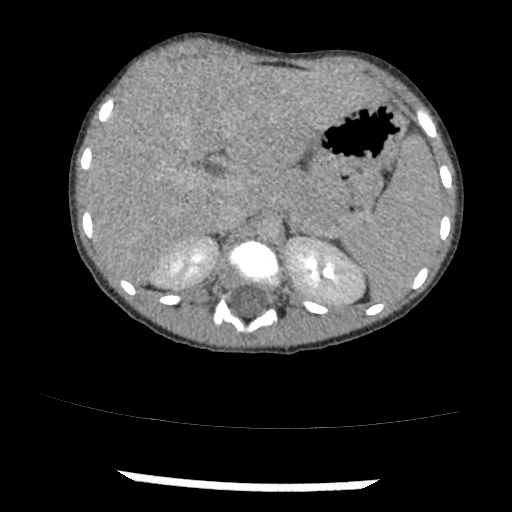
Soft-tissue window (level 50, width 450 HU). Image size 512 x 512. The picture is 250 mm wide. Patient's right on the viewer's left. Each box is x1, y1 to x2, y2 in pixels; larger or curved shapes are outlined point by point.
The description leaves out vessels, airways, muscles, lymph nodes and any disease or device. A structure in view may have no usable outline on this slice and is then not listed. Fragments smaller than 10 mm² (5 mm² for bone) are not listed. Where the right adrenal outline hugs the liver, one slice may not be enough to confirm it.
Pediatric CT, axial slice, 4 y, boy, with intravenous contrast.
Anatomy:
[{"structure": "spinal canal", "location": ["outline [243, 284, 252, 284, 258, 286, 263, 291, 265, 296, 264, 307, 259, 313, 252, 317, 244, 317, 235, 312, 230, 307, 230, 295, 235, 289]"]},
{"structure": "liver", "location": ["outline [191, 59, 288, 70, 365, 74, 377, 82, 385, 96, 339, 115, 316, 131, 294, 163, 273, 182, 272, 206, 232, 227, 174, 243, 155, 261, 149, 280, 133, 282, 112, 271, 96, 250, 90, 203, 94, 148, 122, 99, 145, 74, 162, 64]"]},
{"structure": "spleen", "location": ["outline [414, 133, 419, 133, 425, 140, 439, 180, 441, 211, 437, 240, 429, 261, 414, 276, 406, 294, 395, 301, 377, 303, 370, 298, 367, 273, 343, 245, 341, 238, 360, 224, 371, 221, 392, 179, 404, 141]"]},
{"structure": "stomach", "location": ["outline [374, 103, 393, 106, 405, 123, 403, 140, 393, 161, 388, 164, 358, 165, 324, 158, 311, 152, 314, 140, 324, 128, 346, 114]"]},
{"structure": "pancreas", "location": ["outline [294, 167, 301, 170, 339, 202, 344, 214, 337, 223, 321, 231, 300, 231, 275, 206, 273, 202, 274, 185, 283, 173]"]},
{"structure": "small intestine", "location": ["outline [314, 158, 349, 166, 376, 168, 383, 178, 383, 186, 372, 207, 357, 213, 347, 213, 338, 197, 321, 186, 310, 175, 310, 163]"]},
{"structure": "right kidney", "location": ["outline [196, 237, 209, 237, 218, 244, 219, 254, 212, 272, 204, 280, 191, 287, 166, 289, 157, 286, 152, 281, 151, 272, 158, 259, 172, 246]"]},
{"structure": "left kidney", "location": ["outline [296, 236, 321, 240, 335, 246, 348, 256, 364, 276, 364, 293, 348, 304, 329, 304, 314, 301, 295, 290, 284, 268, 283, 251, 286, 242]"]},
{"structure": "bones", "location": ["x1=80 y1=148 x2=91 y2=169", "x1=82 y1=212 x2=92 y2=237", "x1=99 y1=100 x2=113 y2=121", "x1=121 y1=280 x2=135 y2=295", "x1=160 y1=295 x2=179 y2=304", "outline [222, 299, 225, 302, 229, 312, 241, 322, 244, 328, 247, 328, 254, 320, 271, 309, 275, 312, 276, 319, 269, 325, 260, 326, 252, 331, 248, 331, 245, 329, 239, 331, 231, 322, 228, 322, 223, 319, 221, 323, 217, 324, 214, 321, 214, 314, 216, 312, 218, 304]", "outline [249, 241, 263, 244, 274, 254, 278, 269, 272, 276, 275, 279, 272, 283, 267, 279, 254, 280, 251, 277, 246, 277, 237, 267, 237, 265, 231, 262, 230, 253, 234, 248]", "x1=304 y1=301 x2=327 y2=314", "x1=366 y1=304 x2=383 y2=315", "x1=412 y1=268 x2=427 y2=288", "x1=418 y1=110 x2=436 y2=137", "x1=439 y1=216 x2=450 y2=239", "x1=440 y1=166 x2=451 y2=188"]},
{"structure": "skin surface", "location": ["outline [190, 32, 222, 35, 280, 51, 340, 49, 370, 54, 398, 69, 429, 101, 455, 150, 462, 179, 463, 212, 451, 260, 432, 289, 408, 312, 371, 333, 327, 347, 293, 353, 220, 352, 185, 345, 156, 333, 122, 310, 99, 287, 77, 249, 70, 219, 69, 170, 80, 127, 97, 96, 132, 58, 161, 40]"]}]